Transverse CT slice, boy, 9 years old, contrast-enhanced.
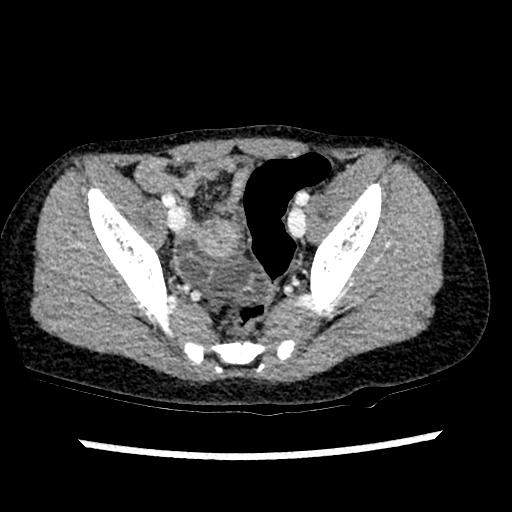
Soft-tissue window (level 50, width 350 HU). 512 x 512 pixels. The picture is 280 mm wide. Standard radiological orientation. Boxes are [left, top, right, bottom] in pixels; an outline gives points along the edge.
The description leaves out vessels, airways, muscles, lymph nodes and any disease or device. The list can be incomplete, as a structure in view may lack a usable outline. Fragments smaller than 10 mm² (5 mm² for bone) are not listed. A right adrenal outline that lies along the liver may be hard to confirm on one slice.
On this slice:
[{"structure": "small intestine", "location": ["outline 229,154 246,154 256,159 241,186 239,203 247,251 263,276 264,289 230,308 225,305 215,312 201,292 184,281 174,265 174,236 187,225 175,191 170,189 155,194 143,191 134,181 133,171 141,160 162,156 179,160 178,164 168,164 163,168 166,173 179,176 195,163 with a hole 223,169 234,175 228,195 215,202 203,219 196,219 191,213 189,199 206,178 216,179"]},
{"structure": "large intestine", "location": ["outline 310,151 325,154 333,162 333,169 322,184 301,189 291,199 285,223 298,246 293,265 281,280 265,317 246,334 236,334 231,329 233,309 240,302 259,296 267,287 264,273 250,252 244,225 242,191 246,179 257,165 268,158 293,157"]},
{"structure": "bones", "location": ["outline 92,188 98,189 104,195 158,257 166,289 165,318 168,332 133,294 101,246 89,215 88,192", "[184, 343, 203, 363]", "[212, 342, 264, 363]", "[278, 340, 294, 359]", "outline 372,184 377,184 381,192 380,216 372,238 341,291 325,308 320,309 312,297 310,288 311,267 316,251"]},
{"structure": "skin surface", "location": ["outline 266,124 388,139 416,153 446,181 475,230 489,282 487,321 472,351 454,366 418,381 364,389 325,403 295,406 161,403 65,382 28,366 18,349 1,298 0,240 2,223 32,181 66,152 93,142"]}]